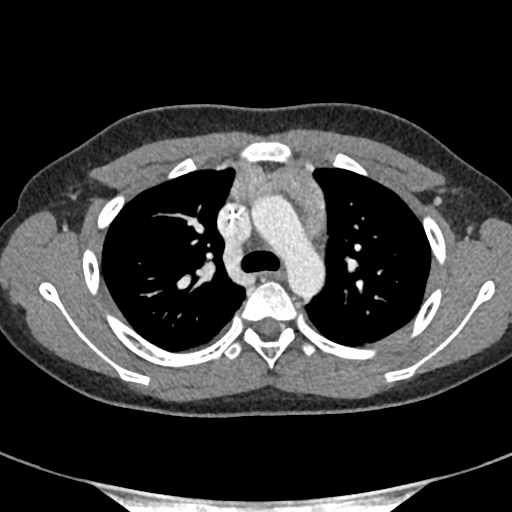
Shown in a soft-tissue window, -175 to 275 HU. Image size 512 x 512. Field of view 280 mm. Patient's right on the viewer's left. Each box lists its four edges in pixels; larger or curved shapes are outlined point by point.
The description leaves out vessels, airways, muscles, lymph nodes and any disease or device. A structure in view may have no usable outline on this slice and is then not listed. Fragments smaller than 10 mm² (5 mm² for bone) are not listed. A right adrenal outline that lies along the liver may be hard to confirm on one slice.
Pediatric CT, axial slice, 13 y, male, with contrast.
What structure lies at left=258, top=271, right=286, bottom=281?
Esophagus.
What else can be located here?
- Spinal canal: left=255, top=317, right=280, bottom=338
- Right lung: outline (228, 169) (232, 171) (233, 178) (223, 204) (215, 214) (215, 229) (223, 241) (220, 261) (231, 282) (243, 289) (243, 298) (229, 319) (208, 340) (183, 349) (166, 349) (147, 339) (128, 320) (112, 296) (102, 270) (106, 236) (115, 218) (143, 192) (192, 172) with a hole (199, 203) (202, 208) (198, 218) (206, 229) (201, 236) (181, 218) (149, 217) (158, 210) (194, 215) with a hole (206, 251) (212, 251) (216, 256) (218, 268) (212, 281) (188, 295) (184, 290) (178, 292) (173, 285) (175, 281) (186, 272) (192, 274) with a hole (160, 287) (165, 290) (156, 296) (138, 295) (141, 291); 48.5 cm²
- Left lung: outline (323, 168) (347, 170) (390, 190) (417, 219) (429, 245) (429, 270) (417, 310) (400, 327) (358, 345) (329, 339) (313, 323) (306, 309) (326, 285) (326, 251) (330, 237) (328, 210) (324, 191) (315, 177) (316, 171) with a hole (346, 255) (354, 257) (360, 264) (351, 274) (345, 269) (343, 258) with a hole (359, 278) (364, 281) (361, 294) (354, 285); 44.5 cm²
- Thymus: outline (243, 163) (259, 164) (268, 173) (285, 165) (306, 170) (323, 193) (325, 209) (323, 234) (313, 238) (307, 233) (299, 205) (281, 191) (264, 193) (255, 197) (248, 204) (232, 199) (230, 191) (234, 177) (238, 167); 10.4 cm²
- Bones: outline (44, 282) (51, 284) (55, 288) (58, 298) (66, 313) (83, 335) (99, 351) (118, 366) (128, 371) (143, 376) (147, 376) (149, 378) (147, 384) (123, 379) (117, 370) (109, 362) (99, 355) (82, 339) (70, 324) (62, 311) (52, 301) (47, 300) (40, 293) (39, 287); left=83, top=250, right=99, bottom=293; outline (120, 196) (123, 198) (123, 203) (120, 209) (107, 225) (99, 227) (98, 217) (103, 208) (110, 201); outline (109, 315) (147, 342) (173, 354) (197, 352) (213, 345) (228, 332) (234, 318) (237, 316) (242, 327) (240, 332) (229, 344) (231, 346) (237, 344) (240, 349) (233, 358) (230, 358) (223, 351) (218, 357) (197, 364) (182, 366) (161, 365) (138, 355) (125, 345) (112, 329) (107, 318); left=169, top=159, right=195, bottom=177; left=242, top=142, right=289, bottom=161; left=242, top=282, right=296, bottom=320; outline (249, 328) (258, 336) (262, 342) (265, 343) (276, 342) (280, 338) (282, 332) (287, 328) (290, 328) (292, 330) (293, 339) (284, 348) (273, 362) (273, 365) (270, 367) (266, 359) (251, 344) (245, 340) (245, 332); outline (300, 315) (304, 323) (309, 328) (325, 339) (335, 344) (348, 348) (372, 350) (374, 353) (373, 355) (364, 359) (354, 359) (341, 357) (333, 353) (324, 351) (300, 329) (298, 325) (298, 317); left=304, top=346, right=313, bottom=355; outline (338, 154) (347, 156) (356, 162) (363, 168) (365, 174) (334, 165) (335, 158); outline (487, 281) (491, 281) (494, 285) (494, 292) (491, 297) (483, 301) (476, 307) (461, 329) (441, 349) (420, 364) (409, 377) (395, 379) (392, 381) (388, 381) (386, 379) (385, 375) (388, 372) (394, 372) (405, 369) (416, 364) (444, 342) (454, 332) (468, 314) (476, 300) (481, 287); outline (437, 290) (440, 291) (441, 296) (433, 317) (418, 334) (413, 336) (412, 334) (417, 315) (428, 298); outline (428, 217) (433, 220) (437, 225) (444, 240) (445, 258) (441, 263) (433, 252) (424, 228) (424, 220)
- Skin surface: outline (308, 102) (361, 104) (400, 116) (426, 130) (510, 191) (509, 361) (438, 395) (396, 407) (331, 415) (180, 417) (127, 409) (87, 397) (45, 373) (1, 337) (0, 225) (37, 172) (113, 122) (149, 108) (174, 104) (228, 104) (264, 109)